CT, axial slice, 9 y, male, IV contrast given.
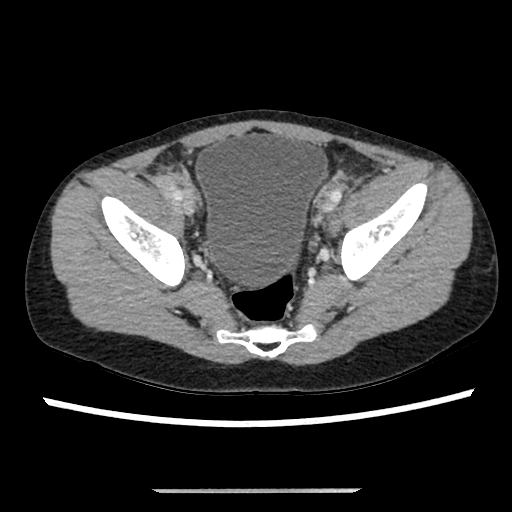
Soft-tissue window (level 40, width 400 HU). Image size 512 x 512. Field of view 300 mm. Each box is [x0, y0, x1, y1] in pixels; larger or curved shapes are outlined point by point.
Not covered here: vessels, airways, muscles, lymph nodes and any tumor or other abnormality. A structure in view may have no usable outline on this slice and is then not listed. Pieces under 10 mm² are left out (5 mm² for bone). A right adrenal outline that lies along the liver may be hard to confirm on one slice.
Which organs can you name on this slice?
Bladder and large bowel.
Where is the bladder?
Outline 245,134 272,134 301,140 321,148 327,161 326,175 307,205 296,258 280,276 258,285 229,279 215,266 206,233 207,202 195,174 196,158 203,149 220,140.
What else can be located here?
Large bowel: outline 292,270 295,273 296,294 286,317 282,321 267,324 249,323 234,311 228,300 228,295 232,288 236,286 254,288 264,286
Bone: outline 107,196 119,200 136,215 177,240 184,256 184,271 177,284 172,286 160,281 116,239 106,223 102,210 102,200; outline 308,324 310,324 315,331 316,335 314,339 311,341 294,342 290,344 284,351 273,357 252,353 245,346 238,343 220,342 217,336 219,330 226,330 231,334 241,334 250,330 273,327 276,329 285,330 287,332 292,332 293,333 289,333 286,336 290,339 296,338 298,336 302,337 303,335 301,333 299,334 298,332 with a hole 254,341 280,341 281,343 277,348 269,352 264,352 252,343; outline 417,183 426,186 426,194 422,208 412,226 368,272 357,279 350,279 341,263 341,247 345,235 350,230 382,214
Body surface (skin): outline 258,109 285,110 354,124 426,148 453,165 477,195 495,242 498,288 493,309 484,323 470,336 409,373 360,389 323,394 204,395 173,391 68,357 42,342 32,327 26,308 25,269 36,225 59,184 86,160 121,144 195,118